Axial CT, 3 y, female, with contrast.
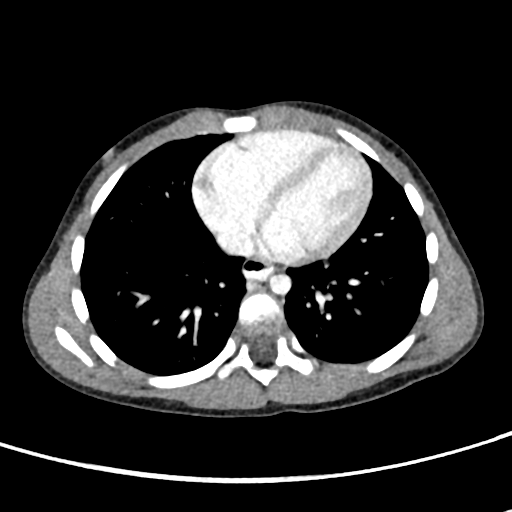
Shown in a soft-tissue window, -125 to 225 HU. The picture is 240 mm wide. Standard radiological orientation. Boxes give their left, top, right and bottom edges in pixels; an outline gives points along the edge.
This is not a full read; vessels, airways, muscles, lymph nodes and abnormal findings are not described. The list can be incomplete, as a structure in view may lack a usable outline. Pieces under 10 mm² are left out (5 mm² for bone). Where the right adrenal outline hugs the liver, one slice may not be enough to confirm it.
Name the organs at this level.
Right lung, right nipple region, heart, esophagus and left lung.
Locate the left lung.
Outline (368, 160) (377, 162) (401, 186) (415, 212) (425, 236) (428, 280) (417, 318) (399, 342) (366, 361) (330, 362) (308, 352) (288, 326) (284, 303) (292, 282) (287, 270) (328, 257) (355, 231) (372, 196).
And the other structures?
- Right lung: outline (207, 135) (227, 137) (212, 148) (195, 168) (189, 189) (191, 201) (220, 251) (226, 256) (241, 259) (244, 291) (233, 327) (211, 360) (179, 373) (152, 373) (118, 356) (94, 326) (82, 290) (81, 269) (86, 237) (98, 211) (132, 166) (165, 144) with a hole (138, 292) (147, 293) (151, 298) (136, 307) (135, 294) with a hole (196, 304) (202, 308) (198, 328) (194, 329) (193, 316) (190, 315) (185, 322) (187, 332) (179, 337) (179, 314) (184, 308)
- Right nipple region: left=99, top=147, right=118, bottom=167
- Heart: outline (269, 129) (307, 131) (341, 142) (355, 150) (371, 171) (371, 194) (357, 227) (333, 253) (303, 265) (287, 266) (277, 261) (227, 252) (202, 219) (193, 200) (194, 176) (210, 154) (230, 140)
- Esophagus: outline (250, 259) (260, 260) (274, 265) (275, 270) (271, 277) (266, 281) (246, 278) (243, 274) (243, 265) (246, 261)
- Bones: outline (57, 327) (60, 327) (65, 330) (81, 350) (88, 356) (92, 362) (90, 366) (59, 342) (55, 332) (55, 329); left=71, top=236, right=83, bottom=272; left=71, top=289, right=87, bottom=322; left=90, top=335, right=115, bottom=365; outline (122, 166) (124, 166) (124, 169) (120, 176) (100, 205) (92, 213) (92, 203) (97, 193) (108, 179); outline (230, 338) (233, 340) (235, 345) (233, 352) (209, 376) (194, 383) (173, 388) (157, 387) (150, 383) (149, 381) (151, 378) (183, 374) (196, 370) (208, 364) (216, 358) (225, 348); outline (243, 345) (245, 345) (247, 348) (247, 354) (252, 362) (252, 369) (275, 370) (277, 372) (266, 385) (254, 377) (242, 365) (233, 367) (224, 377) (219, 376) (219, 372) (234, 360) (239, 354); left=224, top=117, right=255, bottom=131; outline (256, 294) (265, 294) (270, 297) (275, 302) (279, 311) (275, 312) (272, 316) (264, 316) (262, 314) (259, 316) (261, 319) (255, 319) (251, 322) (245, 320) (243, 322) (240, 318) (241, 306) (245, 300); outline (281, 337) (285, 339) (286, 346) (293, 355) (302, 360) (308, 360) (310, 362) (312, 369) (309, 373) (304, 374) (287, 364) (279, 366) (276, 363) (275, 361) (278, 356) (278, 340); left=292, top=339, right=301, bottom=351; outline (338, 130) (344, 130) (359, 138) (374, 151) (378, 158) (375, 159) (354, 147) (338, 132); outline (412, 335) (413, 340) (409, 347) (392, 364) (377, 372) (370, 372) (367, 369) (368, 366) (377, 358) (389, 351) (407, 337); left=405, top=184, right=423, bottom=215; left=421, top=278, right=437, bottom=315; left=426, top=233, right=438, bottom=262
- Skin surface: outline (277, 101) (308, 101) (343, 110) (382, 132) (413, 160) (435, 192) (479, 283) (484, 316) (473, 346) (440, 373) (361, 405) (321, 413) (284, 413) (246, 419) (186, 417) (113, 405) (87, 397) (49, 374) (35, 359) (26, 342) (22, 322) (24, 297) (72, 196) (93, 164) (127, 134) (164, 114) (193, 107) (240, 108)